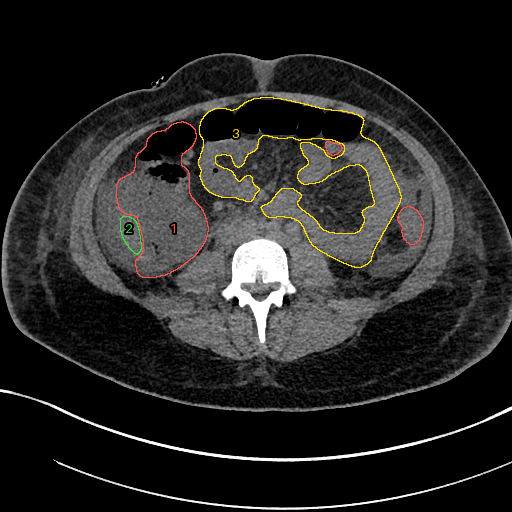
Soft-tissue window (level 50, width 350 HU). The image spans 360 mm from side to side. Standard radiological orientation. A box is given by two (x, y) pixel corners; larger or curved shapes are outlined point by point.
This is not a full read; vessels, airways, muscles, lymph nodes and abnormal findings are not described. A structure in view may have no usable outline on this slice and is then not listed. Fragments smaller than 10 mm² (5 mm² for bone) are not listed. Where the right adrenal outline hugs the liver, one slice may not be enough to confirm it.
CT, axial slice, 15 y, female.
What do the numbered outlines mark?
1: large intestine
2: liver
3: small intestine
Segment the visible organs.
| Structure | Location |
|---|---|
| Liver | (120, 216)-(141, 254) |
| Small intestine | outline (260, 97) (352, 112) (363, 118) (360, 132) (380, 148) (401, 195) (367, 264) (354, 267) (327, 255) (311, 244) (297, 220) (283, 216) (268, 217) (260, 207) (281, 188) (293, 188) (301, 194) (298, 205) (324, 230) (335, 233) (358, 231) (364, 221) (362, 210) (374, 203) (367, 173) (360, 165) (349, 165) (315, 183) (303, 184) (297, 178) (298, 171) (308, 163) (300, 148) (301, 142) (315, 144) (332, 158) (343, 152) (341, 143) (331, 139) (298, 140) (263, 135) (257, 148) (239, 167) (234, 165) (229, 155) (217, 155) (215, 162) (231, 170) (239, 181) (246, 175) (252, 177) (259, 190) (251, 201) (215, 195) (202, 184) (198, 165) (203, 146) (199, 134) (201, 119) (214, 108) (232, 110) |
| Large intestine | outline (181, 121) (190, 124) (196, 133) (193, 145) (181, 156) (181, 164) (189, 173) (189, 192) (205, 215) (207, 236) (198, 252) (177, 269) (165, 275) (142, 277) (135, 266) (143, 247) (140, 227) (135, 216) (119, 209) (116, 184) (133, 171) (135, 157) (152, 133); (325, 141)-(342, 155); (397, 206)-(423, 244) |
| Skeleton | outline (261, 239) (272, 241) (281, 247) (287, 261) (287, 279) (294, 288) (294, 291) (286, 292) (282, 296) (280, 306) (273, 302) (269, 305) (265, 318) (265, 338) (262, 342) (250, 305) (246, 303) (241, 306) (235, 295) (227, 298) (223, 294) (232, 282) (232, 260) (236, 250) (245, 243) with a hole (257, 278) (264, 282) (280, 281) (282, 285) (277, 291) (272, 292) (259, 302) (239, 287) (242, 282) (254, 282) |
| Outer skin contour | outline (228, 52) (264, 59) (319, 54) (350, 62) (396, 86) (428, 112) (449, 135) (473, 165) (510, 227) (511, 323) (488, 354) (444, 383) (361, 405) (315, 411) (231, 411) (183, 405) (127, 389) (59, 357) (16, 326) (1, 296) (1, 232) (12, 203) (34, 165) (67, 130) (103, 104) (128, 92) (157, 88) (193, 60) |